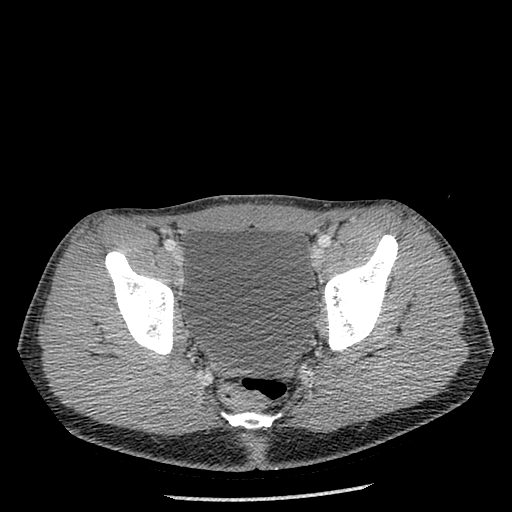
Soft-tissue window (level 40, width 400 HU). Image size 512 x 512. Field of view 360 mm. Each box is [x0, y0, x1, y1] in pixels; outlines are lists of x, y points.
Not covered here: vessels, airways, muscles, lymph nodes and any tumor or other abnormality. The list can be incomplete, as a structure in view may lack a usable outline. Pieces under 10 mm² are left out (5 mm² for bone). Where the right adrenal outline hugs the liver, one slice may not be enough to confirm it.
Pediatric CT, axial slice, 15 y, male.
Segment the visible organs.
[{"structure": "bladder", "location": ["outline 226,229 287,229 301,232 309,239 309,259 317,288 317,318 296,356 281,372 226,373 220,370 184,320 181,299 184,258 180,239 193,230"]},
{"structure": "rectum", "location": ["outline 246,376 273,377 283,380 288,386 287,395 279,403 253,411 235,411 223,405 217,396 216,391 218,387 228,380"]},
{"structure": "bone", "location": ["outline 111,252 121,253 137,274 153,278 170,289 173,295 173,330 169,352 157,353 141,345 128,329 120,313 115,287 106,267 106,257", "outline 247,412 253,412 260,416 273,417 274,419 268,426 245,427 242,425 231,424 224,416 224,414 232,416", "outline 385,235 395,240 397,254 386,278 377,319 364,338 344,349 333,349 329,344 325,287 336,275 364,265"]},
{"structure": "body surface (skin)", "location": ["outline 226,194 283,194 318,200 393,200 408,206 431,223 458,257 491,337 489,359 467,398 431,423 376,447 333,461 280,471 218,473 175,467 104,449 72,433 37,388 22,359 19,345 30,302 54,250 79,221 100,210 163,208"]}]